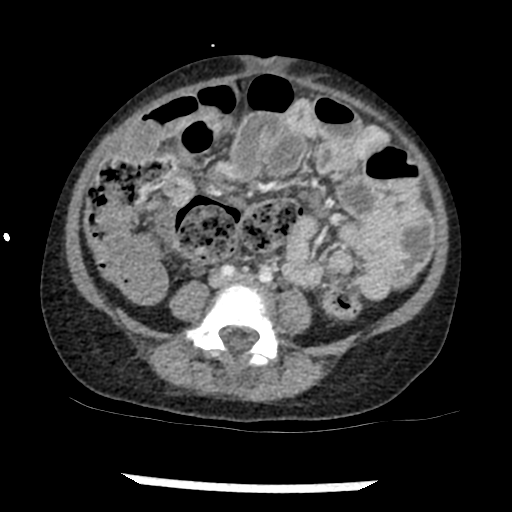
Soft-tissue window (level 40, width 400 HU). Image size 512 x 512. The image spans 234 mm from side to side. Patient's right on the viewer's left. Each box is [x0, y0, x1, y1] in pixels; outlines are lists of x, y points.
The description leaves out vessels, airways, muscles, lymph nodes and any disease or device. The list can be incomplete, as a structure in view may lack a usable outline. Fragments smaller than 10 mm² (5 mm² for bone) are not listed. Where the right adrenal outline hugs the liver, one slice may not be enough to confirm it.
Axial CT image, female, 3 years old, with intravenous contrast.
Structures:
Large intestine: outline 162,153 173,154 178,165 171,176 145,199 137,214 139,223 136,228 149,231 158,240 168,286 162,301 142,306 101,277 84,236 83,202 103,157 136,162; outline 196,192 240,207 274,197 294,197 301,201 305,213 294,224 285,246 280,249 255,254 241,244 234,255 223,261 196,265 177,253 171,231 174,212; [320, 279, 364, 321]
Small intestine: outline 263,71 291,79 299,98 306,97 312,101 327,94 345,102 358,112 365,126 377,124 386,129 390,140 408,150 418,163 421,171 419,192 434,221 435,241 428,262 407,288 391,290 385,298 371,300 360,291 354,280 343,273 333,273 312,290 296,287 281,277 294,228 311,214 320,222 309,240 309,259 314,264 322,263 336,251 344,251 352,257 357,255 336,233 341,224 355,218 341,205 333,183 314,168 316,142 311,138 307,140 303,161 290,175 256,179 220,196 194,191 171,212 170,250 165,250 160,237 144,226 144,205 175,174 180,158 170,150 136,159 118,155 116,149 127,126 156,104 215,82 232,81 241,94 250,78
Bones: outline 232,286 242,286 254,290 261,300 260,303 263,305 261,315 271,324 277,343 275,356 267,358 265,363 256,364 250,361 254,355 251,349 260,335 248,325 227,324 221,327 218,330 218,335 222,341 223,349 204,349 195,345 194,340 188,337 188,332 195,330 202,324 221,295
Skin surface: outline 220,55 300,58 351,76 377,93 409,122 447,181 457,211 461,238 459,284 449,329 439,352 423,372 397,396 376,409 331,421 272,423 217,421 157,411 91,391 71,374 52,344 41,306 42,262 54,210 74,164 104,123 147,86 182,66